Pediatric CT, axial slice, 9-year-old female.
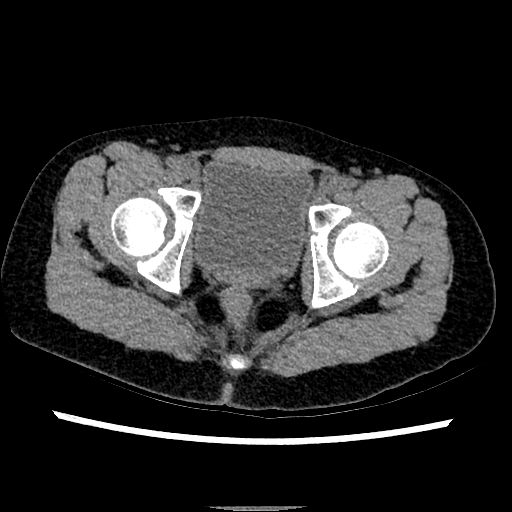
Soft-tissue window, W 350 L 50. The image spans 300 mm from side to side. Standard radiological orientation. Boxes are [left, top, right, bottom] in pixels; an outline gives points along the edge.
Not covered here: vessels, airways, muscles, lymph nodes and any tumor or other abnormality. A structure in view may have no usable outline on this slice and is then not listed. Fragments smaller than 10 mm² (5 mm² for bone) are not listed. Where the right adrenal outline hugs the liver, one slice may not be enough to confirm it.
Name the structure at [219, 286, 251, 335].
Rectum.
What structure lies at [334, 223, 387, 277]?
Head of the left femur.
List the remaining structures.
Bladder: outline 209,162 272,172 301,172 311,176 312,187 305,202 301,248 290,269 279,274 257,274 207,267 198,262 195,241 204,198 203,169
Uterus with cervix: [213, 270, 265, 286]
Head of the right femur: [112, 199, 165, 254]
Remaining bones: outline 166,187 196,191 200,195 199,205 191,218 192,226 180,261 179,290 177,293 165,290 142,275 137,269 139,261 145,262 157,255 174,237 176,215 171,206 158,192 160,188; [231, 359, 242, 367]; outline 326,204 345,206 351,211 349,215 343,217 328,232 326,248 327,256 336,271 354,287 357,287 356,291 347,297 324,306 314,307 312,305 314,272 310,239 318,233 312,229 309,209 314,205
Body surface (skin): outline 231,116 274,118 313,128 397,158 454,191 481,230 495,282 493,319 481,341 462,357 366,401 288,412 248,411 163,397 61,359 21,340 10,324 1,298 1,254 22,203 47,162 70,143 97,132